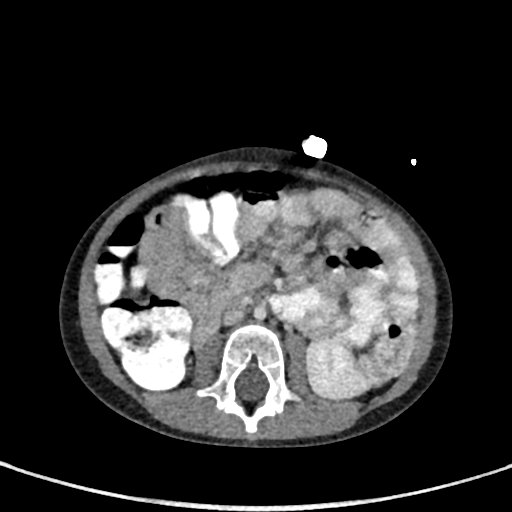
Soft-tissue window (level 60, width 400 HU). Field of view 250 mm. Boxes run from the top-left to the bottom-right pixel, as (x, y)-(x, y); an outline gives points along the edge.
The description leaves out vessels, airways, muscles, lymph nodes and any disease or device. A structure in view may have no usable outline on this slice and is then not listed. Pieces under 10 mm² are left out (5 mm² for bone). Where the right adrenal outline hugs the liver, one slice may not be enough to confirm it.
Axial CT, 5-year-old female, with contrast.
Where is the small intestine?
Outline (288, 187) (293, 190) (341, 190) (397, 229) (417, 269) (416, 320) (395, 315) (377, 321) (371, 326) (371, 345) (354, 350) (337, 337) (307, 338) (290, 323) (281, 321) (264, 298) (243, 296) (235, 308) (221, 314) (219, 327) (204, 345) (192, 342) (194, 318) (187, 303) (180, 297) (160, 295) (148, 286) (148, 268) (139, 257) (140, 245) (148, 228) (146, 215) (154, 206) (169, 201) (178, 193) (208, 200) (221, 192) (246, 190) (273, 195).
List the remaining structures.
- Large intestine: outline (134, 211) (140, 212) (146, 222) (137, 260) (146, 269) (147, 289) (156, 296) (182, 301) (192, 321) (190, 350) (184, 358) (185, 374) (177, 385) (166, 390) (145, 389) (131, 380) (117, 351) (107, 341) (100, 322) (94, 263) (117, 223); (188, 169)-(286, 199); outline (396, 317) (404, 317) (414, 322) (416, 327) (415, 344) (403, 370) (390, 381) (374, 386) (360, 364) (359, 357) (374, 344) (373, 327) (378, 323)
- Left kidney: outline (320, 338) (339, 340) (349, 348) (369, 383) (366, 391) (348, 398) (329, 399) (320, 396) (312, 389) (306, 370) (306, 357) (310, 342)
- Bones: outline (246, 326) (261, 326) (276, 336) (283, 360) (285, 386) (299, 398) (298, 401) (287, 399) (280, 411) (260, 418) (254, 431) (248, 431) (238, 415) (220, 409) (213, 396) (199, 393) (217, 382) (222, 369) (223, 351) (229, 338) (234, 332) with a hole (246, 365) (259, 365) (269, 381) (264, 404) (250, 417) (235, 402) (234, 391) (235, 379)
- Skin surface: outline (244, 145) (284, 148) (303, 157) (309, 155) (344, 166) (363, 176) (411, 213) (434, 243) (445, 265) (453, 318) (443, 363) (416, 401) (392, 420) (367, 433) (329, 445) (278, 451) (184, 441) (139, 425) (108, 407) (82, 382) (68, 358) (60, 331) (60, 293) (68, 262) (90, 225) (119, 198) (157, 174) (210, 152)